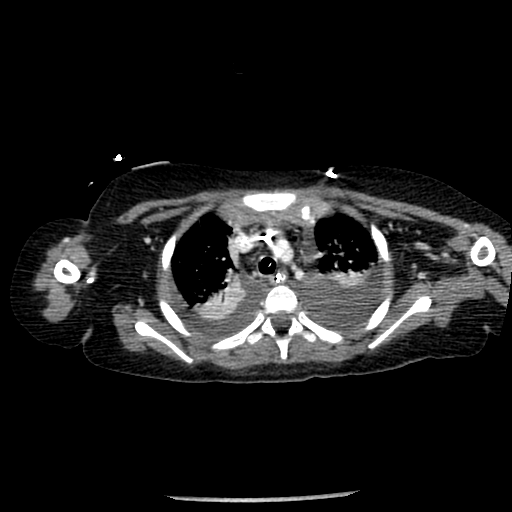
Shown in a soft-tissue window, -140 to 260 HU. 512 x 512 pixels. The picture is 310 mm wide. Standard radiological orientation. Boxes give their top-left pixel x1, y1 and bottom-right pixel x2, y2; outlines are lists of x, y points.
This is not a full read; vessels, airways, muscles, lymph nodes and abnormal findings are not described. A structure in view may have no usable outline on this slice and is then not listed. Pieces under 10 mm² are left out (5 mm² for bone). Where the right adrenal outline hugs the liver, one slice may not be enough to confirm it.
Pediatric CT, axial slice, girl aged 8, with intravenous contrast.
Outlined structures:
Spinal canal: x1=272 y1=311 x2=290 y2=329
Right lung: outline [209, 214, 228, 228, 225, 235, 225, 249, 231, 265, 226, 269, 220, 287, 202, 295, 200, 301, 190, 302, 178, 287, 172, 269, 172, 258, 184, 235]; about 13.2 cm² on this slice
Left lung: outline [337, 215, 343, 215, 352, 219, 369, 235, 376, 255, 365, 267, 342, 269, 336, 262, 328, 269, 320, 267, 320, 260, 326, 252, 320, 249, 316, 242, 315, 227, 320, 220]; about 9.4 cm² on this slice
Esophagus: x1=272 y1=270 x2=287 y2=283
Skeleton: x1=53 y1=259 x2=80 y2=283; outline [138, 321, 142, 321, 147, 324, 154, 331, 170, 341, 190, 358, 191, 361, 186, 361, 161, 340, 152, 336, 144, 336, 138, 333, 135, 328, 135, 324]; outline [162, 301, 165, 302, 173, 310, 180, 320, 184, 329, 189, 334, 188, 335, 178, 331, 167, 320, 160, 305]; x1=162 y1=236 x2=175 y2=268; outline [259, 313, 263, 315, 263, 320, 248, 334, 252, 335, 260, 333, 261, 337, 258, 340, 251, 343, 246, 338, 242, 343, 230, 348, 218, 349, 213, 347, 218, 342, 235, 335, 247, 327]; x1=243 y1=193 x2=295 y2=211; x1=261 y1=318 x2=274 y2=335; x1=265 y1=286 x2=297 y2=312; x1=277 y1=338 x2=289 y2=358; outline [300, 312, 303, 312, 307, 318, 319, 326, 335, 332, 341, 337, 341, 339, 337, 342, 329, 342, 327, 340, 323, 340, 303, 324, 301, 325, 302, 330, 300, 332, 295, 332, 290, 335, 289, 329, 292, 325, 292, 319, 295, 318, 297, 320]; x1=301 y1=206 x2=310 y2=219; x1=304 y1=334 x2=315 y2=341; outline [387, 299, 389, 303, 385, 315, 376, 326, 367, 329, 366, 328, 370, 318, 378, 307]; outline [422, 296, 429, 297, 431, 301, 426, 311, 419, 311, 409, 315, 379, 343, 373, 347, 369, 347, 371, 343, 392, 326, 413, 305, 416, 300]; outline [372, 226, 381, 233, 385, 240, 388, 254, 387, 260, 385, 260, 381, 256, 375, 240, 373, 238]; x1=470 y1=236 x2=495 y2=265
Outer skin contour: outline [158, 161, 239, 170, 366, 164, 400, 168, 439, 180, 510, 224, 510, 298, 501, 323, 479, 350, 464, 357, 426, 359, 362, 375, 280, 383, 187, 383, 130, 375, 101, 367, 76, 349, 51, 345, 34, 337, 18, 321, 10, 304, 12, 274, 28, 238, 53, 220, 83, 216, 120, 174]